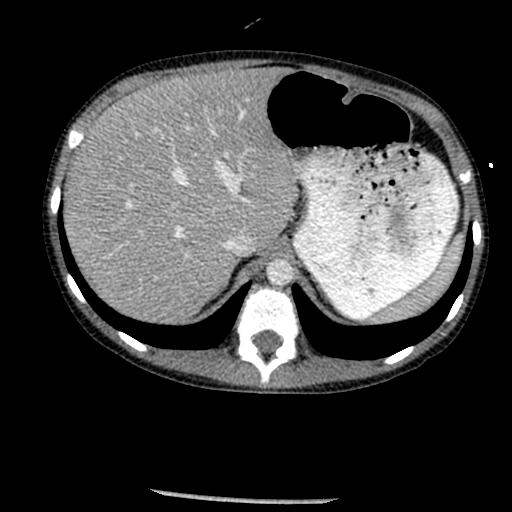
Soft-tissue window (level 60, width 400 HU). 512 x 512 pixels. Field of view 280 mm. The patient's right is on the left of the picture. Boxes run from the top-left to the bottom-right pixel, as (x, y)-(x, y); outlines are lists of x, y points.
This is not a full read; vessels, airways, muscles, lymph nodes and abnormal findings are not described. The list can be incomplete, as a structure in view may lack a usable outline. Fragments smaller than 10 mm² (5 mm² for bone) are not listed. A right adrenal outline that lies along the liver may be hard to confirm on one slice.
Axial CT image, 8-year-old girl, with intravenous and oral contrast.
Anatomy:
The spinal canal is at (254, 331)-(280, 352). The right lung is at outline (62, 235) (77, 270) (95, 296) (124, 318) (142, 324) (177, 327) (197, 324) (212, 316) (245, 286) (246, 291) (231, 328) (216, 345) (203, 349) (160, 347) (141, 341) (116, 328) (90, 304) (69, 271) (62, 250). Left lung at outline (468, 242) (471, 246) (471, 259) (461, 290) (441, 322) (416, 343) (382, 357) (352, 359) (327, 355) (308, 338) (292, 292) (294, 286) (327, 319) (339, 326) (363, 328) (411, 320) (434, 307) (452, 286). Liver at outline (272, 67) (291, 69) (270, 88) (266, 97) (267, 121) (274, 135) (291, 153) (296, 182) (295, 198) (284, 226) (264, 247) (237, 260) (221, 287) (191, 319) (180, 323) (160, 323) (137, 319) (119, 311) (106, 302) (83, 275) (64, 224) (63, 201) (68, 172) (84, 136) (113, 102) (150, 84) (203, 73). The spleen is at outline (458, 232) (462, 232) (464, 237) (461, 257) (451, 280) (438, 299) (425, 310) (411, 317) (384, 323) (369, 322) (368, 319) (371, 316) (410, 293) (437, 269) (454, 236). The stomach is at outline (295, 71) (312, 72) (401, 106) (410, 117) (410, 139) (442, 161) (457, 190) (457, 221) (437, 264) (416, 285) (363, 318) (346, 317) (334, 309) (304, 267) (292, 243) (302, 211) (303, 193) (292, 149) (272, 127) (268, 99) (279, 81). Bones: (51, 187)-(60, 212); (67, 275)-(84, 301); (69, 131)-(82, 147); (119, 332)-(145, 351); outline (261, 289) (274, 290) (284, 294) (289, 299) (297, 327) (297, 332) (293, 338) (293, 357) (274, 368) (267, 381) (263, 382) (259, 369) (250, 361) (242, 359) (239, 353) (240, 334) (238, 331) (246, 301) (251, 294) with a hole (263, 329) (274, 330) (284, 341) (276, 351) (278, 357) (267, 365) (257, 355) (257, 349) (250, 340) (253, 334); (386, 347)-(412, 364); (447, 295)-(462, 320); (460, 171)-(470, 182); (472, 222)-(481, 244). The skin surface is at outline (215, 50) (298, 52) (368, 67) (420, 89) (451, 118) (479, 171) (487, 212) (487, 257) (469, 315) (457, 335) (440, 352) (406, 373) (360, 389) (321, 394) (242, 393) (185, 385) (145, 371) (101, 345) (78, 322) (60, 290) (44, 237) (46, 180) (62, 131) (86, 100) (118, 74) (161, 58).